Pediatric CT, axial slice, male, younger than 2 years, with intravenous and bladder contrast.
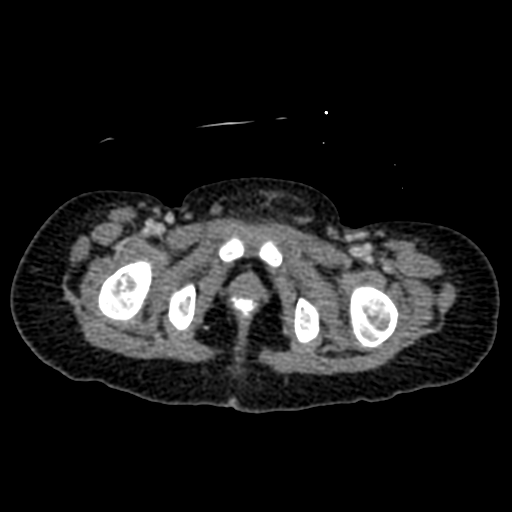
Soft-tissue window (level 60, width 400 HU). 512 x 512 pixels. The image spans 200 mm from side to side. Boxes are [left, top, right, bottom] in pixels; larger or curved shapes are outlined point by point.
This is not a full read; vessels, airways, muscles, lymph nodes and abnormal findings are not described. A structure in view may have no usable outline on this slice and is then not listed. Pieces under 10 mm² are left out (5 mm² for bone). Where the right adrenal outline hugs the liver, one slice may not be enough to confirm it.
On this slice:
The rectum is at outline 230,294 253,296 259,301 261,305 258,312 251,320 249,329 245,337 241,337 237,334 236,315 230,309 227,302 227,297. The prostate is at [232, 270, 260, 294]. Right proximal femur: [98, 261, 151, 320]. Left proximal femur at [350, 286, 398, 346]. The other bones are at [168, 285, 195, 330]; [219, 238, 243, 261]; [259, 241, 281, 266]; [294, 298, 319, 342]. Skin surface: outline 250,177 283,179 307,185 320,192 351,223 431,223 457,231 475,243 489,261 499,289 496,331 480,363 453,382 381,400 298,410 246,412 219,406 156,402 104,384 72,378 46,364 27,345 13,317 13,280 29,242 56,209 74,197 94,191 132,191 174,201 204,185.